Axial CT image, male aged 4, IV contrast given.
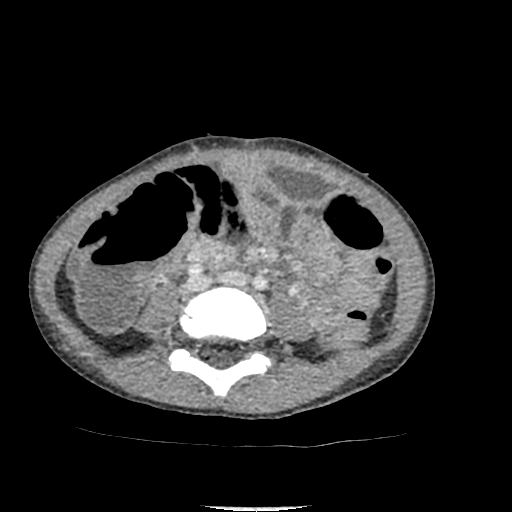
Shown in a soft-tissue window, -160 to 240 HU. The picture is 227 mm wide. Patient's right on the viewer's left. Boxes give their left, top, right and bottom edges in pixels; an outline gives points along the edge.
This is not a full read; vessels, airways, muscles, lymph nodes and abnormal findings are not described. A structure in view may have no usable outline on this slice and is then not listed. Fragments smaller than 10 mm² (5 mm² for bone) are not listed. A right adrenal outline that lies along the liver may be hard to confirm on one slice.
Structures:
Large bowel: outline (161, 170) (179, 176) (192, 186) (197, 212) (185, 238) (141, 288) (137, 313) (131, 325) (120, 333) (101, 333) (87, 325) (76, 312) (73, 286) (65, 274) (66, 261) (94, 217) (137, 183); left=316, top=306, right=371, bottom=350; area 28.1 cm². Small bowel: outline (226, 158) (266, 159) (309, 168) (330, 177) (366, 203) (383, 225) (386, 245) (395, 264) (377, 307) (348, 305) (328, 327) (318, 330) (297, 303) (296, 289) (278, 284) (265, 268) (216, 268) (194, 262) (175, 277) (159, 273) (158, 269) (190, 233) (199, 212) (196, 189) (171, 169) (180, 164); area 47.3 cm². The bone is at outline (178, 349) (184, 349) (191, 357) (196, 358) (217, 370) (227, 369) (241, 361) (249, 359) (254, 353) (260, 353) (265, 356) (270, 364) (263, 373) (242, 376) (234, 382) (229, 387) (226, 394) (222, 396) (216, 395) (213, 389) (196, 375) (181, 370) (173, 370) (171, 368) (169, 357); outline (220, 287) (235, 288) (253, 299) (261, 310) (266, 323) (265, 330) (261, 334) (243, 340) (216, 334) (195, 337) (184, 330) (180, 319) (189, 302) (204, 292). Body surface (skin): outline (210, 135) (279, 137) (311, 145) (367, 175) (406, 211) (419, 230) (431, 259) (434, 298) (421, 339) (395, 371) (356, 393) (321, 407) (278, 418) (240, 419) (182, 413) (126, 399) (84, 378) (51, 349) (36, 323) (29, 296) (32, 260) (47, 231) (69, 207) (111, 178) (166, 148).